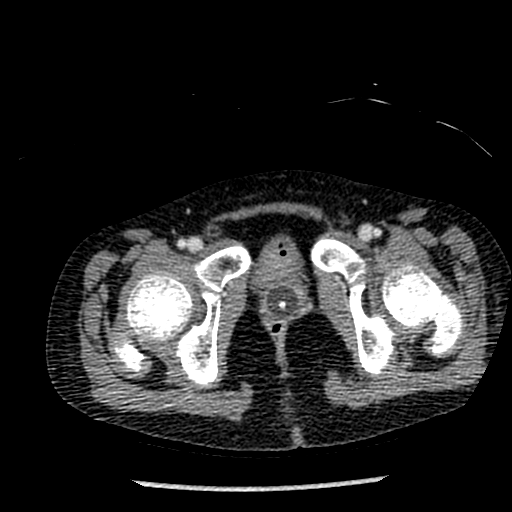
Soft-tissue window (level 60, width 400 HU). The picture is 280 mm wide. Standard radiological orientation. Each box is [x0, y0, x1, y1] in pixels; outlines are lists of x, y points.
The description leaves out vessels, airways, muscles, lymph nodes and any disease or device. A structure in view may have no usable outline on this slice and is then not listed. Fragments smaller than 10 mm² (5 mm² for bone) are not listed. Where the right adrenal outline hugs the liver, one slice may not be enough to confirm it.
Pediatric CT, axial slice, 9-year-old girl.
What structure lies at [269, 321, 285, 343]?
Rectum.
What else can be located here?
- Large bowel: [270, 234, 295, 258]; area 1.4 cm²
- Bladder: [263, 282, 300, 318]; area 3.3 cm²
- Uterus with cervix: [251, 244, 303, 293]; area 4.9 cm²
- Upper right femur: outline 125,342 131,345 143,356 139,361 140,367 137,371 127,366 116,353 115,349 117,347 120,347; outline 150,275 163,275 176,280 184,287 191,301 191,309 185,325 176,335 167,339 157,340 143,337 137,334 128,322 127,305 130,293 143,278; area 11.6 cm²
- Upper left femur: outline 403,266 419,268 459,312 461,318 459,333 450,347 442,352 436,353 432,350 431,340 437,331 434,320 413,325 402,323 390,313 384,303 382,285 385,278 390,272; area 11.6 cm²
- Remaining bones: outline 204,292 210,292 219,296 220,314 216,334 218,371 213,381 207,384 200,384 188,377 176,352 178,350 178,342 182,337 193,326 199,326 206,317 207,304 202,296; [195, 246, 250, 291]; [311, 239, 367, 282]; outline 362,283 364,287 361,292 360,301 364,314 368,318 380,317 393,333 391,337 391,345 393,347 387,359 387,364 376,374 367,371 359,360 355,326 349,308 350,289; [424, 321, 436, 336]
- Body surface (skin): outline 287,169 334,174 446,202 467,211 489,230 510,260 510,298 487,364 465,401 448,413 373,439 335,447 272,453 221,451 164,441 96,421 68,404 55,389 48,373 46,327 56,283 74,249 104,227 209,184